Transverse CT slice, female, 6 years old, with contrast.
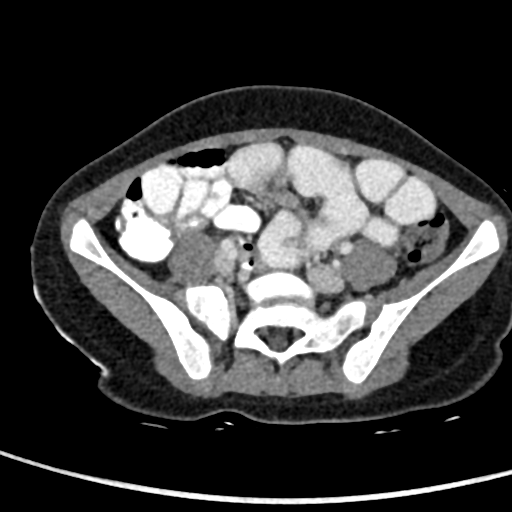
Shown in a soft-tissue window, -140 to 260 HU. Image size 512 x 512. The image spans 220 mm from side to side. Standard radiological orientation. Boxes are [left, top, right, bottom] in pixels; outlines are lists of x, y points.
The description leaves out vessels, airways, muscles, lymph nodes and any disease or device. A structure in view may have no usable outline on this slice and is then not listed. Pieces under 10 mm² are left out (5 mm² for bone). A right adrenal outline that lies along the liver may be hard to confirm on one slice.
Outlined structures:
- Small intestine: outline 257,142 272,142 284,150 295,145 311,146 349,162 352,168 363,159 388,160 425,182 435,196 436,208 425,218 404,224 399,230 399,244 393,249 362,234 354,234 340,239 328,251 313,256 296,269 248,271 240,266 238,245 243,240 254,244 259,235 256,232 221,230 210,221 203,228 189,229 179,235 165,216 154,212 147,204 143,176 158,163 189,150 222,146 231,151; 45.8 cm²
- Large intestine: outline 139,174 142,178 145,205 153,214 164,218 175,233 175,241 168,254 156,262 141,261 129,255 120,245 115,228 116,216 128,184; outline 438,211 446,216 448,222 448,234 441,254 435,259 420,265 407,265 405,260 406,249 401,238 402,228 409,224 421,222; 9.3 cm²
- Bones: outline 81,219 87,222 102,249 120,270 148,292 171,302 187,318 190,327 208,347 210,369 205,377 194,379 188,374 179,360 168,331 139,292 111,270 71,249 70,240 73,228; outline 196,286 216,286 222,291 227,301 227,308 230,313 227,336 224,339 220,338 204,321 199,319 189,309 186,300 186,290 190,287; outline 355,301 361,301 365,305 363,322 331,349 297,353 281,363 275,357 257,349 235,345 239,327 259,306 267,308 291,304 304,307 317,318 327,320 346,304 with a hole 267,324 293,325 306,334 284,352 273,352 253,333 256,327; outline 275,272 291,274 300,279 311,290 311,296 306,298 301,295 277,295 264,298 259,302 256,302 248,293 247,286 252,281; outline 486,220 495,228 498,248 451,273 428,290 401,321 364,379 359,383 349,380 343,370 346,356 356,343 369,335 371,326 383,306 410,298 439,277 459,257 480,225
- Skin surface: outline 258,84 316,87 365,101 411,127 510,202 510,343 494,376 476,393 447,407 362,423 270,425 236,416 196,421 157,419 125,409 110,400 101,390 85,358 48,320 34,294 30,249 40,216 56,190 80,168 178,106 219,90